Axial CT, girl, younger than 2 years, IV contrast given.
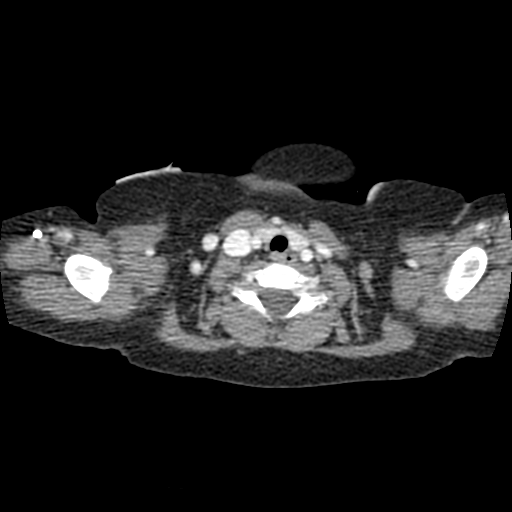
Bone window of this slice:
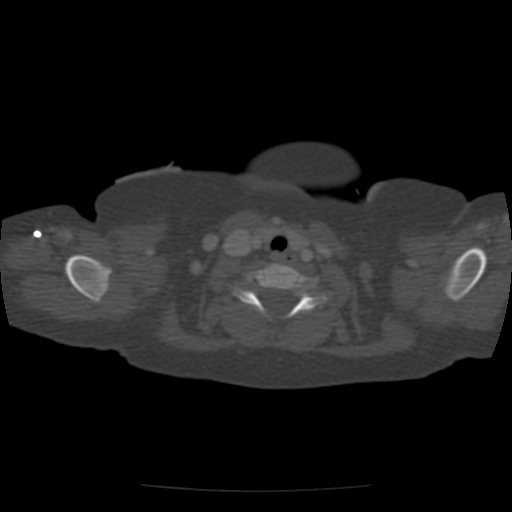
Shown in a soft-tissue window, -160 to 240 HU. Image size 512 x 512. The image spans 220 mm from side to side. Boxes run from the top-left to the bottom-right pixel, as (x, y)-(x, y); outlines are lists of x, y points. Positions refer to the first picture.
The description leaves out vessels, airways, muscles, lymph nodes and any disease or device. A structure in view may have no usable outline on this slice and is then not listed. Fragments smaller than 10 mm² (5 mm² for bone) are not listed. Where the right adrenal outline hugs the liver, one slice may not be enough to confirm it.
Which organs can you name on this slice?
Spinal canal and esophagus.
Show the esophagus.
At (268, 253)-(296, 261).
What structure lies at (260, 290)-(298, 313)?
Spinal canal.
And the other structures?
Bones: (65, 254)-(111, 302); outline (235, 289) (243, 296) (256, 296) (264, 308) (265, 312) (262, 313) (253, 306) (244, 303) (233, 293); outline (305, 280) (307, 283) (313, 284) (313, 286) (307, 290) (308, 292) (310, 292) (311, 296) (320, 296) (323, 294) (326, 297) (326, 299) (321, 303) (317, 304) (309, 311) (298, 312) (292, 316) (287, 317) (286, 316) (300, 300) (301, 297) (297, 294) (297, 289) (294, 286) (295, 283) (297, 284); (445, 247)-(487, 300)
Skin surface: outline (298, 143) (328, 146) (344, 156) (349, 172) (340, 190) (347, 195) (357, 194) (387, 180) (412, 179) (469, 196) (495, 197) (506, 204) (510, 209) (511, 229) (510, 304) (489, 350) (414, 378) (301, 388) (262, 388) (151, 371) (110, 351) (71, 345) (32, 333) (17, 325) (3, 307) (0, 272) (2, 222) (46, 207) (86, 211) (115, 182) (137, 172) (160, 167) (233, 172) (274, 149)